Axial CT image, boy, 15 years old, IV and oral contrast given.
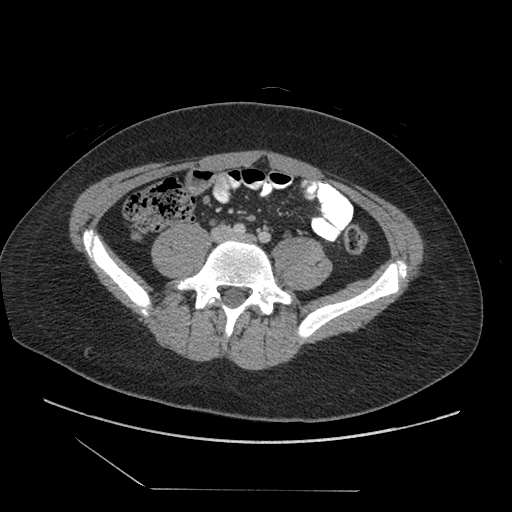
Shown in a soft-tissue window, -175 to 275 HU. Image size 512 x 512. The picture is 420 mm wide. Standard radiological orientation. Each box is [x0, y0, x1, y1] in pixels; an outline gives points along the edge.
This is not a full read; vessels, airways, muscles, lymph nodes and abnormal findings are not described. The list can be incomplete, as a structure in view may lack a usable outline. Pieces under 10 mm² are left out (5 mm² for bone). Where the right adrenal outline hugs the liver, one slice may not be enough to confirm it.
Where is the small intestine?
Outline 248,167 284,172 293,176 295,181 286,189 274,189 269,195 262,197 259,197 254,190 239,186 233,191 229,191 227,200 223,204 214,197 214,187 212,185 199,193 194,193 188,187 185,180 186,172 189,168 207,172 222,172; outline 301,179 328,182 353,204 352,216 335,240 328,241 311,228 312,218 318,215 321,210 316,200 307,201 302,197 299,186 299,181.
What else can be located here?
Large intestine: outline 166,175 176,176 184,184 186,190 197,199 195,222 193,224 176,223 154,234 146,233 135,239 131,236 128,225 121,215 122,202 131,192 146,188; outline 353,223 358,224 368,234 367,243 364,248 356,255 348,253 344,247 344,232 346,228
Skeleton: outline 86,231 91,231 93,236 97,236 105,251 115,264 147,294 149,303 145,307 134,302 96,263 93,257 90,256 83,239 84,233; [142, 310, 146, 314]; outline 228,241 252,244 260,249 269,262 275,284 290,297 289,303 275,301 269,313 264,313 257,304 247,305 236,318 229,335 225,329 227,316 223,306 231,309 240,306 251,295 253,290 250,287 218,285 216,290 219,297 215,297 211,303 200,308 196,307 198,294 193,287 181,289 178,287 181,281 196,275 211,253; outline 398,262 405,265 406,274 403,277 399,274 398,275 397,291 349,309 333,317 308,336 304,337 299,334 299,327 309,314 321,307 342,302 359,295 371,287 391,264 396,264
Outer skin contour: outline 218,102 279,104 331,114 374,132 418,168 455,220 481,289 481,332 475,349 461,366 424,391 368,415 330,423 269,423 177,409 125,395 93,383 17,341 1,290 0,251 23,216 70,166 107,136 165,112